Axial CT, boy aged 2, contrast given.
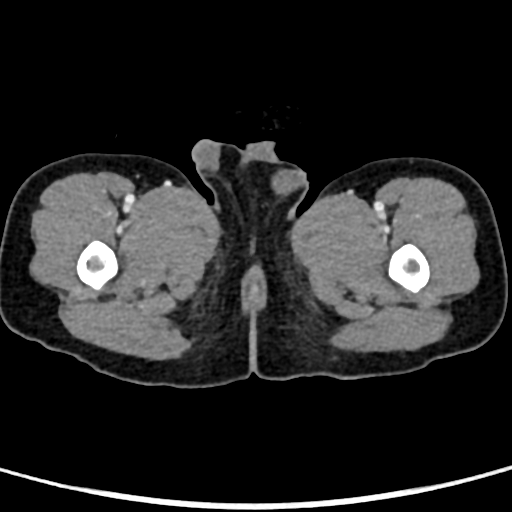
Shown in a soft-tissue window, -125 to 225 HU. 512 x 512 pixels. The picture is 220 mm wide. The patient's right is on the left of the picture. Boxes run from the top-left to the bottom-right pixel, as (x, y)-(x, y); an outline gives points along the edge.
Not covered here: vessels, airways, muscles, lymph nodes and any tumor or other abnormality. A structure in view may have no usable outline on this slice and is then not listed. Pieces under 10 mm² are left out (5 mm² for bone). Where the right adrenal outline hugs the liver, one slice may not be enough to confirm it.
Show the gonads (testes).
At (191, 139)-(220, 170); (271, 168)-(305, 195); about 2.8 cm² on this slice.
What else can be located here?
- Skeleton: (77, 241)-(117, 289); (389, 244)-(429, 292)
- Outer skin contour: outline (202, 137) (230, 141) (263, 138) (315, 184) (324, 183) (361, 164) (395, 157) (430, 158) (461, 169) (482, 188) (495, 214) (510, 263) (510, 309) (492, 336) (480, 346) (408, 373) (365, 379) (246, 379) (193, 389) (141, 385) (117, 379) (1, 325) (1, 220) (29, 176) (54, 161) (92, 152) (143, 155) (183, 166) (192, 156) (189, 154) (192, 145)